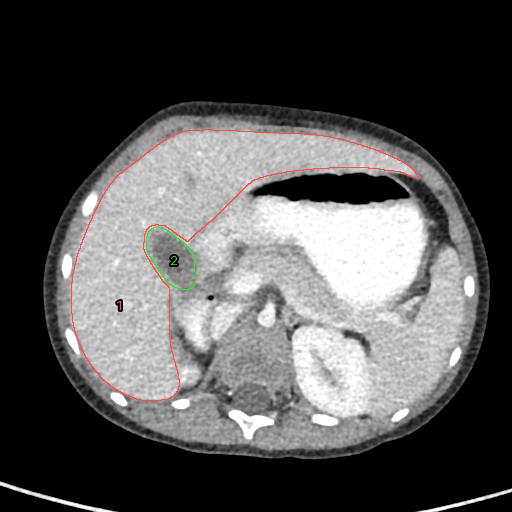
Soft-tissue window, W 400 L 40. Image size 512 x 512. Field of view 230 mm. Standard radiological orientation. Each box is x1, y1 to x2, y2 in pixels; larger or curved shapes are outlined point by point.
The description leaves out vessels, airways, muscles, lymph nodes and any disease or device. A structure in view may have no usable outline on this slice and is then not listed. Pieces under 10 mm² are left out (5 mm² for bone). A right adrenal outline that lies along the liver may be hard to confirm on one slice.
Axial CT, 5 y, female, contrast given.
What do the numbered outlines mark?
1: liver
2: gallbladder
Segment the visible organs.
[{"structure": "liver", "location": ["outline [202, 129, 330, 136, 397, 158, 418, 176, 367, 167, 276, 173, 249, 183, 188, 241, 164, 225, 150, 226, 144, 235, 143, 248, 169, 287, 170, 345, 179, 386, 168, 399, 140, 400, 105, 382, 80, 347, 71, 313, 74, 264, 92, 215, 113, 179, 173, 134]"], "area": "62.7 cm²"},
{"structure": "gallbladder", "location": ["x1=146 y1=227 x2=195 y2=289"], "area": "4.3 cm²"},
{"structure": "spleen", "location": ["outline [445, 247, 457, 255, 463, 287, 461, 316, 451, 351, 436, 378, 418, 397, 393, 413, 375, 416, 372, 413, 372, 359, 377, 351, 399, 347, 407, 339, 428, 295, 432, 266]"], "area": "15.2 cm²"},
{"structure": "stomach", "location": ["outline [322, 170, 384, 172, 403, 183, 418, 200, 428, 226, 427, 245, 409, 288, 396, 305, 385, 311, 368, 311, 345, 298, 324, 281, 304, 247, 296, 242, 247, 247, 211, 277, 197, 280, 196, 253, 190, 248, 190, 242, 246, 189, 266, 178]"], "area": "42.2 cm²"},
{"structure": "pancreas", "location": ["outline [282, 244, 299, 246, 317, 275, 334, 294, 380, 319, 408, 322, 410, 329, 404, 340, 397, 346, 377, 349, 365, 333, 328, 319, 285, 290, 262, 285, 263, 275, 257, 270, 243, 274, 228, 288, 225, 286, 224, 272, 244, 251]"], "area": "11.9 cm²"},
{"structure": "duodenum", "location": ["x1=172 y1=291 x2=219 y2=353"], "area": "3.7 cm²"},
{"structure": "left kidney", "location": ["outline [305, 325, 332, 328, 362, 346, 370, 367, 372, 386, 367, 413, 349, 417, 324, 413, 303, 394, 294, 370, 292, 337, 295, 329]"], "area": "11.9 cm²"},
{"structure": "bones", "location": ["x1=62 y1=254 x2=71 y2=277", "x1=65 y1=329 x2=79 y2=353", "x1=82 y1=193 x2=97 y2=215", "x1=111 y1=392 x2=126 y2=405", "x1=172 y1=399 x2=189 y2=408", "outline [232, 410, 239, 410, 248, 416, 265, 416, 271, 418, 273, 420, 273, 423, 258, 427, 253, 432, 251, 437, 248, 439, 245, 437, 240, 425, 233, 418, 230, 417, 229, 412]", "x1=312 y1=414 x2=337 y2=425", "x1=392 y1=408 x2=408 y2=421", "x1=449 y1=347 x2=460 y2=365", "x1=464 y1=276 x2=474 y2=296"]},
{"structure": "skin surface", "location": ["outline [196, 100, 276, 104, 371, 120, 415, 141, 451, 177, 483, 242, 489, 271, 489, 305, 481, 346, 467, 377, 451, 399, 425, 424, 402, 437, 345, 457, 296, 459, 203, 454, 159, 443, 121, 428, 93, 409, 71, 384, 54, 353, 44, 313, 44, 266, 58, 220, 80, 183, 131, 131, 168, 106]"]}]